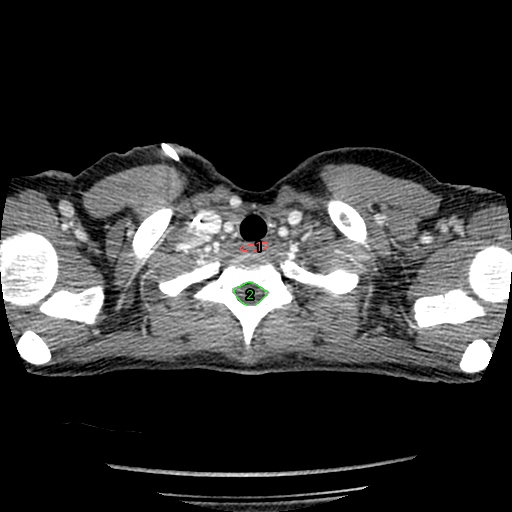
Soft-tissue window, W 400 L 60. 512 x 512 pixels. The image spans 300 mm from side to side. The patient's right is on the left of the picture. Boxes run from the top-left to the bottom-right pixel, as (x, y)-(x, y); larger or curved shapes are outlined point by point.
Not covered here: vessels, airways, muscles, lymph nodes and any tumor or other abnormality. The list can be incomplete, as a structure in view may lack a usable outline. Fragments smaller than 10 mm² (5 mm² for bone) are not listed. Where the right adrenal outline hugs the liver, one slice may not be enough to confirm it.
Transverse CT slice, boy aged 14.
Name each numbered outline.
1: esophagus
2: vertebral canal
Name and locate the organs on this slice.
Vertebral canal: (233, 282)-(267, 305)
Esophagus: (240, 242)-(267, 250)
Bone: outline (25, 232) (38, 234) (50, 243) (58, 258) (58, 267) (55, 282) (48, 293) (35, 303) (18, 305) (4, 298) (3, 273) (0, 265) (1, 245) (3, 240); (18, 330)-(50, 363); (40, 287)-(103, 323); outline (161, 209) (168, 209) (170, 211) (170, 216) (168, 224) (166, 226) (166, 230) (155, 243) (157, 245) (155, 247) (150, 248) (151, 250) (153, 250) (153, 252) (142, 262) (141, 258) (135, 253) (133, 245) (134, 235) (144, 220); outline (198, 261) (205, 262) (207, 264) (218, 262) (219, 266) (217, 272) (200, 281) (191, 283) (174, 296) (170, 296) (160, 289) (160, 284) (162, 282) (174, 279) (185, 273) (191, 273) (196, 269) (200, 268) (203, 265) (199, 264) (197, 262); outline (268, 264) (279, 274) (291, 299) (288, 303) (283, 304) (283, 307) (274, 308) (267, 312) (256, 324) (247, 343) (240, 320) (225, 304) (202, 300) (195, 297) (195, 294) (209, 283) (217, 280) (229, 266) (235, 266) (242, 270) (253, 270) with a hole (245, 281) (252, 281) (269, 293) (254, 305) (244, 305) (236, 299) (232, 289); outline (289, 257) (292, 258) (290, 260) (292, 262) (313, 274) (327, 275) (334, 270) (343, 270) (346, 272) (351, 272) (357, 277) (355, 287) (348, 292) (340, 294) (334, 293) (322, 285) (305, 283) (299, 281) (294, 277) (289, 277) (285, 275) (285, 272) (282, 268) (284, 262); outline (333, 201) (340, 201) (347, 204) (359, 214) (365, 224) (366, 233) (363, 241) (367, 246) (365, 246) (360, 241) (356, 241) (349, 238) (336, 226) (329, 213) (330, 204); (414, 289)-(484, 327); (460, 339)-(490, 372); (469, 246)-(511, 301)
Body surface (skin): outline (156, 143) (184, 146) (201, 155) (234, 183) (253, 190) (273, 184) (317, 153) (343, 147) (377, 147) (407, 156) (446, 182) (478, 186) (497, 193) (510, 212) (510, 300) (493, 351) (481, 374) (466, 383) (439, 383) (334, 371) (246, 375) (207, 369) (135, 369) (73, 377) (44, 376) (31, 371) (20, 355) (1, 300) (1, 212) (12, 184) (20, 177) (39, 172) (77, 172) (108, 154)